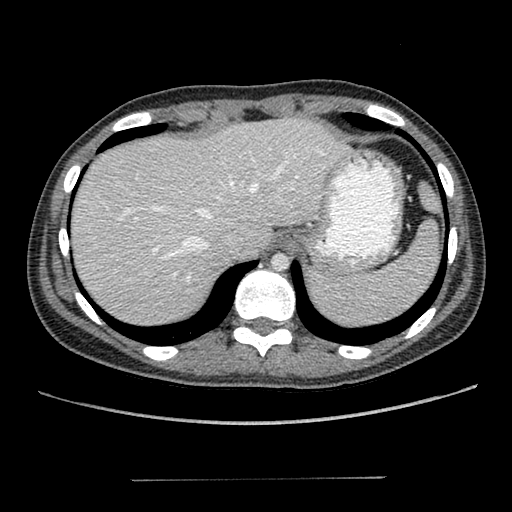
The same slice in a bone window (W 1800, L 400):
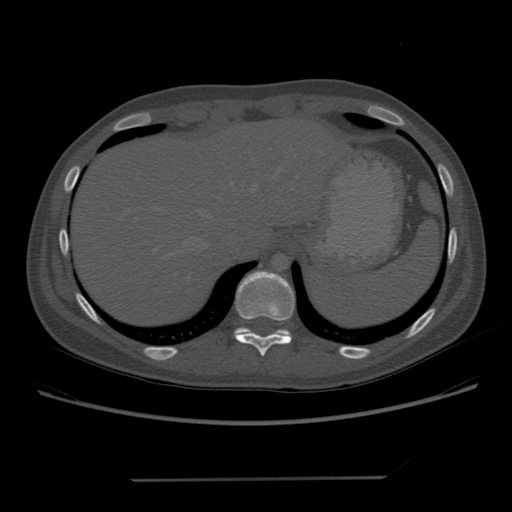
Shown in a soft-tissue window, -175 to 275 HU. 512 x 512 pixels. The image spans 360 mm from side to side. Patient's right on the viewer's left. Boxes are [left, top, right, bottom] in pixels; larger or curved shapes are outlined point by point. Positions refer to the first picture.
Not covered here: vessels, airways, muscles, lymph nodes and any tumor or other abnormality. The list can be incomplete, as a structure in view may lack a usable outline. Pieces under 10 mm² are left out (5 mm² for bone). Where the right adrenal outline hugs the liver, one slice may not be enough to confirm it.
CT, axial slice, boy, 15 years old, with intravenous and oral contrast.
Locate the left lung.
Outline 294,263 299,267 303,287 312,307 332,324 347,330 378,326 398,318 426,293 434,282 442,264 444,265 444,271 441,285 434,299 413,322 398,333 372,343 354,345 321,337 313,333 303,323 296,307 296,289 292,279 292,265; outline 347,113 361,114 369,118 373,118 381,122 382,125 374,129 361,127 347,119.
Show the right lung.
Outline 246,262 254,262 255,265 245,272 237,283 231,306 225,316 211,329 185,341 169,345 144,343 116,330 98,312 101,310 119,322 140,328 154,328 184,322 203,308 216,282 226,271; outline 153,124 163,125 163,128 160,131 149,135 134,137 116,143 110,147 106,147 103,149 102,148 102,145 112,135 117,132 128,130 131,128 139,128 141,126 150,126.
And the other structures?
- Spinal canal: [254, 316, 274, 335]
- Esophagus: [276, 229, 294, 243]
- Liver: outline 290,117 312,120 347,144 347,149 325,176 319,209 314,217 300,223 273,226 267,248 256,257 225,266 214,278 198,308 183,319 158,325 129,323 112,315 93,299 76,268 71,224 79,186 99,155 116,146 151,136 196,139 235,124
- Spleen: outline 428,218 434,219 438,225 439,260 426,289 405,311 379,323 345,327 329,320 315,307 308,295 305,267 344,277 373,272 402,256 409,249 420,225; [417, 180, 441, 213]
- Stomach: outline 358,148 382,152 400,168 405,184 401,230 393,251 383,263 362,272 329,273 313,265 310,255 295,240 295,229 311,224 318,217 329,173 344,155
- Bones: [59, 229, 69, 255]; [63, 165, 79, 191]; outline 76,293 79,293 90,305 101,323 97,323 94,321 83,310 76,299; outline 145,112 147,112 150,116 150,120 148,123 127,127 119,130 115,130 113,128 114,125 122,118 132,114; [144, 346, 177, 360]; outline 240,327 245,327 261,336 266,336 279,329 286,329 290,333 292,338 288,344 272,344 266,350 265,353 261,355 256,347 251,344 241,343 234,337 234,331; [235, 270, 294, 321]; [339, 346, 370, 359]; outline 370,105 376,105 392,111 403,120 403,124 395,125 370,115 367,112 367,109; outline 431,308 434,308 435,311 428,323 416,334 411,337 406,337 412,325; outline 438,164 442,164 451,176 453,182 453,193 451,196 448,195 444,189 438,171; [448, 228, 457, 262]
- Skin surface: outline 315,79 352,82 392,96 429,123 459,159 479,211 485,247 485,280 477,311 457,338 415,363 372,381 308,391 208,389 141,377 86,359 65,348 47,331 36,313 28,287 28,241 46,181 62,154 77,138 122,104 161,90 202,84 251,86